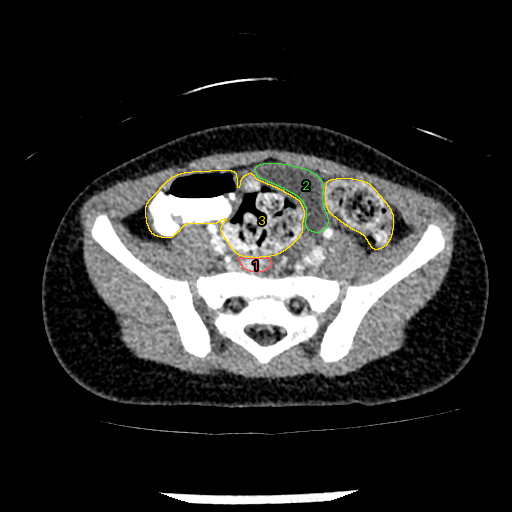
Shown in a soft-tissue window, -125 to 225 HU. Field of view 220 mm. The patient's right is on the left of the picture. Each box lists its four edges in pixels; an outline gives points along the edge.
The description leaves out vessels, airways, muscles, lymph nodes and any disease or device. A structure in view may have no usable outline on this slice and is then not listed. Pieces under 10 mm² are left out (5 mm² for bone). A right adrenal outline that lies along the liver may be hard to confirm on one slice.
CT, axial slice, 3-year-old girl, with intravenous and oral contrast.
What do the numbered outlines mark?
1: rectum
2: bladder
3: large bowel
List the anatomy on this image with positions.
Large bowel: outline (210, 170) (234, 171) (238, 187) (241, 178) (251, 173) (298, 199) (304, 210) (299, 237) (280, 253) (252, 257) (237, 254) (228, 244) (220, 230) (223, 219) (216, 223) (185, 224) (171, 237) (151, 233) (146, 223) (145, 206) (159, 188) (177, 174); outline (336, 178) (352, 178) (367, 182) (387, 203) (393, 214) (393, 229) (386, 245) (378, 249) (372, 248) (362, 234) (341, 222) (328, 211) (325, 203) (325, 186) (328, 180); area 23.6 cm²
Rectum: left=238, top=257, right=271, bottom=272
Bladder: outline (263, 163) (281, 163) (297, 166) (313, 172) (321, 179) (323, 184) (322, 201) (328, 218) (325, 229) (319, 232) (307, 229) (305, 225) (306, 208) (303, 202) (293, 193) (256, 175) (255, 167); area 4.3 cm²
Bone: outline (99, 216) (105, 216) (108, 219) (119, 240) (136, 259) (165, 278) (178, 283) (185, 282) (193, 308) (209, 337) (209, 351) (204, 356) (194, 355) (186, 350) (172, 314) (158, 293) (103, 248) (93, 237) (92, 229); outline (230, 274) (243, 274) (263, 281) (315, 278) (335, 284) (337, 293) (321, 312) (314, 310) (301, 295) (285, 298) (283, 304) (293, 316) (313, 316) (317, 326) (310, 336) (263, 363) (216, 325) (216, 319) (221, 314) (237, 315) (250, 300) (243, 295) (231, 295) (214, 308) (200, 293) (200, 279) with a hole (255, 322) (281, 325) (287, 335) (271, 346) (260, 346) (243, 331) (245, 325); outline (430, 225) (438, 227) (441, 231) (443, 248) (396, 282) (370, 306) (359, 323) (351, 346) (345, 355) (335, 361) (324, 360) (320, 354) (324, 335) (338, 315) (348, 291) (351, 288) (369, 286) (383, 280) (413, 251)
Body surface (skin): outline (264, 121) (314, 124) (349, 135) (427, 176) (457, 200) (475, 228) (488, 275) (485, 321) (471, 358) (453, 379) (440, 388) (412, 399) (382, 405) (145, 406) (118, 403) (87, 390) (67, 373) (55, 356) (42, 314) (44, 267) (55, 232) (68, 207) (99, 176) (154, 147) (205, 128)